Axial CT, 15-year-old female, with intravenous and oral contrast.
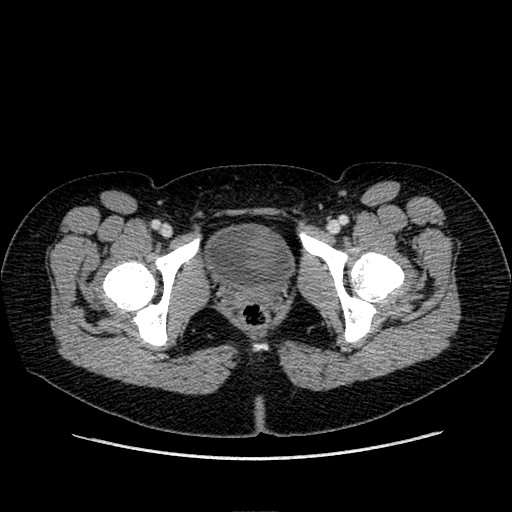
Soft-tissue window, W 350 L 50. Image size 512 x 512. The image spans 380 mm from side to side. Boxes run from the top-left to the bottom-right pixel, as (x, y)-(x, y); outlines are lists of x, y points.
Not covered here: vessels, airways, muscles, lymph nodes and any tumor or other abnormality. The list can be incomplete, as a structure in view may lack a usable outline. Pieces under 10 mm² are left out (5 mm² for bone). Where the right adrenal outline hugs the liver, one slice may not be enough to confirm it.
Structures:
[{"structure": "bladder", "location": ["outline (238, 221) (253, 221) (271, 226) (288, 242) (295, 259) (295, 269) (291, 279) (280, 289) (264, 294) (237, 295) (219, 287) (209, 276) (203, 260) (206, 240) (216, 230)"]},
{"structure": "rectum", "location": ["(240, 302)-(268, 331)"]},
{"structure": "head of the right femur", "location": ["(103, 262)-(153, 310)"]},
{"structure": "head of the left femur", "location": ["(352, 253)-(403, 302)"]},
{"structure": "remaining bones", "location": ["outline (195, 239) (198, 240) (197, 250) (192, 257) (179, 266) (173, 278) (165, 318) (167, 338) (165, 343) (159, 346) (151, 344) (140, 336) (139, 328) (133, 319) (141, 309) (150, 304) (156, 305) (162, 298) (164, 283) (162, 273) (156, 265) (156, 260)", "(252, 343)-(268, 351)", "outline (302, 233) (322, 241) (347, 256) (342, 270) (342, 284) (346, 293) (350, 297) (362, 299) (370, 303) (375, 309) (370, 322) (370, 328) (365, 334) (353, 342) (349, 342) (344, 335) (346, 326) (344, 311) (328, 265) (322, 257) (311, 254) (304, 247) (300, 237)"]},
{"structure": "body surface (skin)", "location": ["outline (371, 161) (420, 165) (453, 179) (481, 207) (510, 264) (510, 293) (493, 348) (481, 364) (451, 383) (384, 417) (338, 431) (293, 437) (194, 437) (143, 427) (100, 411) (52, 386) (26, 366) (2, 297) (1, 260) (23, 218) (54, 188) (76, 178) (112, 171) (138, 172) (157, 182) (167, 182) (216, 166) (281, 164) (336, 176) (354, 164)"]}]